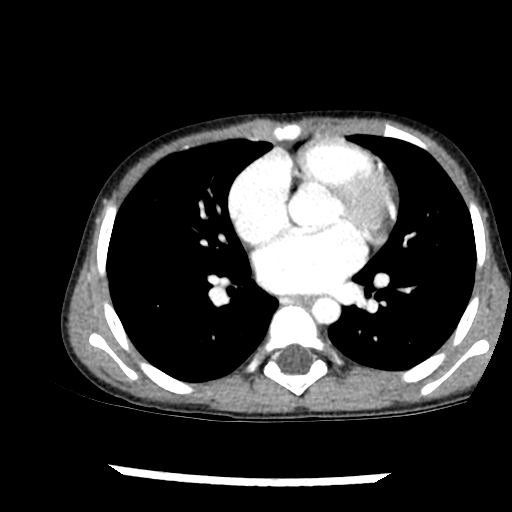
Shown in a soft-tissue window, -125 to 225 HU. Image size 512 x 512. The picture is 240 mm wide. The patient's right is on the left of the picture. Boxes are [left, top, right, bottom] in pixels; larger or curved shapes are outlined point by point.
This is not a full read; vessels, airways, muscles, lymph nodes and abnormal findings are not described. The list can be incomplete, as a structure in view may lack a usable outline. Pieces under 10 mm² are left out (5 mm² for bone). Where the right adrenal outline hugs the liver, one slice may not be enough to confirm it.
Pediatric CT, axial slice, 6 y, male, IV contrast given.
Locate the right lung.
Outline 235,140 269,145 266,151 235,175 227,190 225,205 235,237 249,265 248,279 274,298 277,306 261,340 236,367 212,379 187,381 149,361 130,338 110,293 106,267 108,249 114,223 124,201 157,164 175,154 with a hole 214,170 212,191 222,207 221,217 215,212 213,202 204,189 with a hole 201,197 210,215 207,222 199,218 197,201 with a hole 189,224 204,232 210,242 209,248 203,248 197,242 199,237 188,227 with a hole 218,231 226,235 230,242 227,246 217,241 215,234 with a hole 207,273 226,275 235,283 243,284 244,288 234,292 230,304 216,309 207,300 210,286 205,280.
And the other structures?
Heart: outline 321,137 345,140 370,156 387,186 387,213 369,238 367,260 347,279 317,294 271,292 259,282 248,248 234,225 228,202 230,189 247,167 275,148 282,148 295,156 304,144
Spinal canal: outline 292,344 297,344 304,347 311,354 311,364 308,369 303,373 285,373 278,365 278,358 280,354 286,347
Esophagus: [293, 295, 317, 305]
Left lung: outline 356,136 392,138 424,150 459,193 471,221 475,266 471,292 463,311 447,338 432,353 403,369 383,369 361,363 341,351 328,334 345,308 354,306 368,314 375,314 381,307 386,308 388,303 378,299 376,293 387,288 392,281 385,271 377,271 369,284 354,280 388,241 400,213 400,187 394,173 377,153 354,141 with a hole 413,229 418,235 403,250 401,239 with a hole 414,283 418,286 409,296 393,289 395,285
Bones: outline 93,333 96,333 101,336 121,361 136,374 137,377 135,379 131,379 123,371 118,363 105,350 93,346 89,342 89,337; outline 111,207 115,209 115,214 107,245 104,270 101,273 98,269 97,241 99,237 101,224 106,214 106,211; outline 105,304 111,307 121,324 127,342 127,349 120,345 114,337 108,325 104,312; outline 142,364 147,364 159,370 186,385 191,390 187,393 176,393 163,388 146,374 142,369; [250, 361, 255, 369]; outline 317,360 321,360 324,363 326,368 325,373 298,395 264,373 266,365 272,361 276,364 280,372 283,374 305,375 310,370 312,364; outline 286,306 298,306 310,316 315,325 315,336 322,344 320,349 303,346 296,342 269,350 266,348 271,339 270,331 274,316; [274, 125, 299, 139]; outline 387,125 417,138 425,146 423,147 398,137 385,135 384,132; outline 439,354 443,354 444,356 442,361 428,375 416,381 406,381 404,379 405,373 427,359; outline 482,339 484,339 489,345 487,351 481,354 468,357 433,390 427,394 422,393 421,390 425,385 439,379 449,371 456,362 477,341; outline 475,298 477,298 478,305 473,321 462,340 459,343 454,344 455,333 460,320 470,303; outline 472,205 477,209 484,228 485,256 483,262 480,265 478,262 474,228 470,212 470,207
Skin surface: outline 318,109 376,110 419,121 451,141 478,176 510,260 510,303 491,354 471,391 454,405 411,415 337,421 250,422 158,411 118,399 94,385 68,354 62,337 61,312 88,217 112,173 143,145 190,124 247,113